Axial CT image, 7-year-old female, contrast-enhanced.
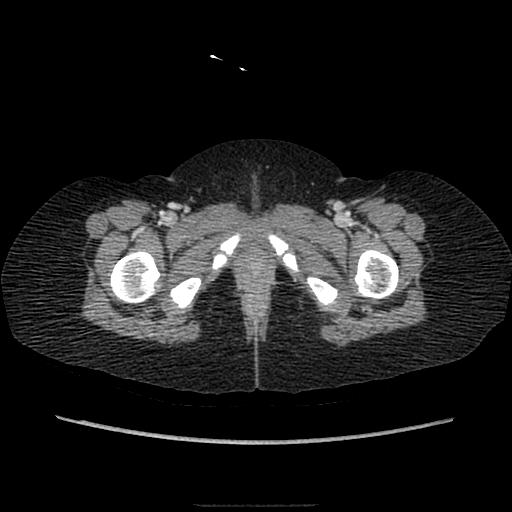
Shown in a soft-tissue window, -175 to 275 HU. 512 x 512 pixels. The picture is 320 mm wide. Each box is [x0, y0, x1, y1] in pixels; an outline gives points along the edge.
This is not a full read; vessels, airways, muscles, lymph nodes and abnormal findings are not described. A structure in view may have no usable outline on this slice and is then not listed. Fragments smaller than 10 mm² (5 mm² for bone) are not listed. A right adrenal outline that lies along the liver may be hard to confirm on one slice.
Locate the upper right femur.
Outline 136,252 145,252 151,256 159,276 153,283 154,293 145,300 134,303 124,301 114,293 111,286 111,274 119,260.
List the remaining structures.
Rectum: [249, 281, 261, 303]
Upper left femur: outline 368,250 373,250 390,257 396,263 398,268 398,277 394,289 383,297 365,296 358,290 358,285 355,280 358,261 360,256
Remaining bones: outline 192,277 196,277 200,280 199,287 191,301 185,307 179,307 178,304 173,300 170,295 170,292 177,285; [213, 253, 226, 268]; [220, 235, 238, 254]; [269, 235, 288, 255]; [282, 253, 296, 270]; outline 309,277 316,277 326,282 337,291 337,295 331,303 324,304 317,298 317,296 307,282
Body surface (skin): outline 240,139 274,139 303,146 356,178 372,179 412,170 431,174 457,188 489,217 510,244 510,297 499,322 471,352 455,361 388,379 294,393 243,391 209,394 169,389 67,365 29,349 17,339 1,297 1,263 22,227 50,197 69,184 89,177 132,181 165,174 207,148